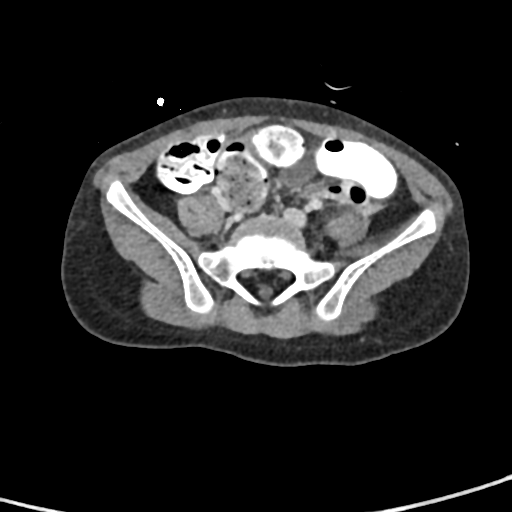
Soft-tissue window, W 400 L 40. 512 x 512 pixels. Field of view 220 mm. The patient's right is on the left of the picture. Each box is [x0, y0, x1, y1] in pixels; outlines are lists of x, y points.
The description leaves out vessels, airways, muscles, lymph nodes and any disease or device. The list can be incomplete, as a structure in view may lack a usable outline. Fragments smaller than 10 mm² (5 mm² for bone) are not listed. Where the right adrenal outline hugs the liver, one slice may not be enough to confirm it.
Axial CT, 4 y, girl, contrast given.
Structures:
- Small bowel: outline 206,133 232,135 215,160 212,172 214,185 211,186 210,193 180,194 165,186 155,174 159,154 175,140 191,139; outline 306,148 314,149 314,164 316,169 315,174 303,185 294,187 285,185 279,177 280,170 289,168 297,164 304,157
- Large bowel: outline 271,124 287,126 299,132 304,141 303,154 290,166 266,167 270,188 264,204 254,212 237,212 216,184 216,162 231,141; outline 327,137 363,142 388,159 398,176 395,191 384,199 361,205 344,205 320,197 303,199 300,195 306,190 338,184 341,181 338,177 320,172 316,166 315,151
- Bone: outline 115,181 118,181 122,185 134,205 147,220 186,253 199,280 213,302 207,311 195,311 187,305 183,280 178,266 162,243 108,200 107,192 111,184; outline 254,235 283,239 297,250 304,252 312,261 331,264 333,273 315,286 301,289 282,302 274,304 273,301 296,281 295,274 289,269 274,265 242,269 234,277 257,302 252,303 206,272 198,259 202,253 214,253 228,246 234,247 242,238; outline 425,210 429,210 433,213 435,229 430,233 412,239 385,252 371,262 347,291 340,312 334,318 322,318 317,312 317,307 337,282 344,270 349,265 369,256 393,241
- Body surface (skin): outline 244,96 293,98 336,106 400,138 434,162 451,179 465,216 469,279 459,312 442,333 422,345 367,363 282,367 208,349 148,349 118,345 89,333 76,320 62,287 62,246 70,210 92,163 115,144 169,118 199,106